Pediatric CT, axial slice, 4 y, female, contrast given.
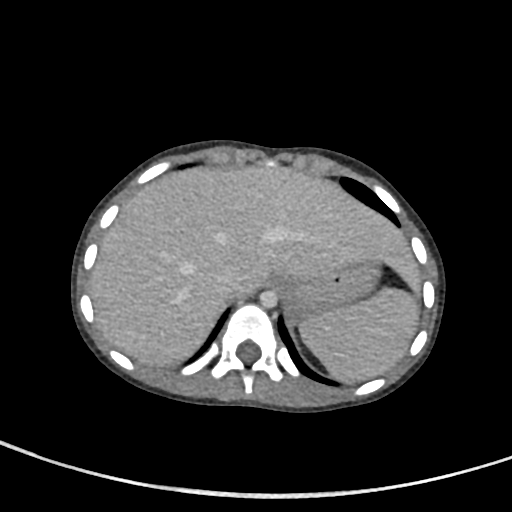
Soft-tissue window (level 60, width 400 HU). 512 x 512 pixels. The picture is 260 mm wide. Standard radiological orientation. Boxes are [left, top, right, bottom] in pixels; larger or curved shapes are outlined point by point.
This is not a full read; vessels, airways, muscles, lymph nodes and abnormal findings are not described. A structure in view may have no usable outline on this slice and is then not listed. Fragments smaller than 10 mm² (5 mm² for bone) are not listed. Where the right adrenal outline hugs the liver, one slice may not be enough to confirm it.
Outlined structures:
[{"structure": "spinal canal", "location": ["[238, 344, 257, 364]"]},
{"structure": "left lung", "location": ["outline 280,323 285,329 299,359 314,374 320,377 321,379 308,376 298,368 298,366 292,358 288,346 282,338 279,329", "outline 347,178 362,184 368,190 370,190 392,212 394,218 391,219 387,215 365,203 353,193 351,193 342,183 342,180"], "area": "2.9 cm²"},
{"structure": "esophagus", "location": ["[267, 275, 282, 288]"]},
{"structure": "liver", "location": ["outline 201,165 288,166 337,183 401,232 418,267 420,294 387,262 375,258 357,259 304,277 273,273 262,288 244,297 238,277 224,272 217,277 217,287 227,305 201,345 184,361 171,367 158,367 144,364 118,350 102,335 91,297 92,272 104,236 120,208 146,184 167,172"], "area": "97.7 cm²"},
{"structure": "spleen", "location": ["outline 384,289 409,293 416,305 416,324 404,353 389,368 369,377 354,381 335,377 303,340 300,330 303,319 306,315 329,312 367,300"], "area": "19.1 cm²"},
{"structure": "stomach", "location": ["outline 363,260 379,260 382,263 379,282 368,297 334,309 306,313 296,323 290,320 279,291 285,276 308,278"], "area": "9.9 cm²"},
{"structure": "bones", "location": ["[80, 295, 93, 321]", "[84, 244, 97, 268]", "[100, 206, 118, 227]", "[110, 351, 132, 369]", "[138, 163, 168, 183]", "outline 213,344 217,346 217,352 200,369 191,374 184,374 182,372 185,367 204,356 210,350", "outline 248,305 259,308 267,316 271,324 275,340 274,360 281,374 278,380 272,379 265,370 254,370 252,368 261,357 262,351 259,345 251,338 241,341 235,349 235,355 243,365 242,369 229,369 219,377 215,377 212,374 212,370 222,356 222,339 232,316 240,308", "[244, 376, 252, 393]", "[277, 348, 298, 376]", "[356, 379, 383, 394]", "[375, 186, 399, 211]", "[410, 331, 426, 354]", "[412, 237, 426, 263]", "[423, 282, 434, 307]"]},
{"structure": "skin surface", "location": ["outline 207,140 322,148 344,154 385,179 422,220 443,265 443,310 429,354 398,388 368,403 327,411 288,412 202,405 141,389 112,372 90,350 74,319 70,290 74,253 88,217 121,179 147,159 170,148"]}]